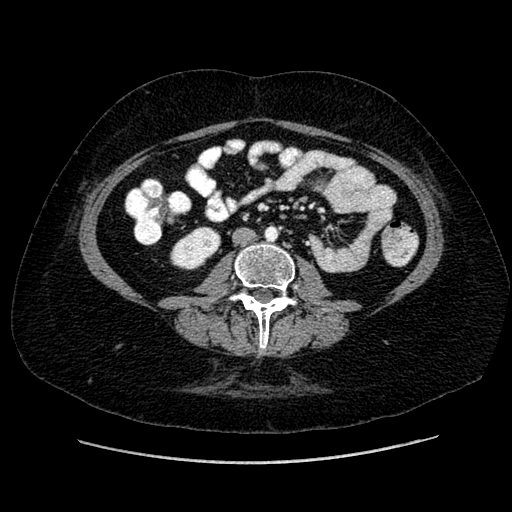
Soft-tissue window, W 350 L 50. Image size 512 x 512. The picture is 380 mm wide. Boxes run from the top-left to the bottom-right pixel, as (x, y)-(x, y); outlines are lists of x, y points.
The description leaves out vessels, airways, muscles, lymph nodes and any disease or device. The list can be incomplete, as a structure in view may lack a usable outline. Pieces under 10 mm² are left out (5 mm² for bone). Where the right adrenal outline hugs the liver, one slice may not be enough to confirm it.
Axial CT image, girl, 13 years old, with intravenous and oral contrast.
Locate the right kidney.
At (172, 227)-(220, 268); about 7.6 cm² on this slice.
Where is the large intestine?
Outline (148, 178) (157, 179) (161, 183) (164, 194) (173, 191) (184, 192) (189, 198) (190, 206) (174, 223) (165, 225) (161, 229) (159, 238) (154, 243) (144, 245) (135, 237) (134, 231) (137, 221) (126, 211) (124, 202) (130, 189); (381, 220)-(418, 267); about 22.5 cm² on this slice.
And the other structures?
Small intestine: outline (238, 138) (244, 143) (242, 149) (224, 157) (212, 170) (215, 185) (229, 197) (240, 199) (261, 186) (274, 172) (268, 163) (255, 167) (248, 161) (249, 148) (261, 140) (285, 147) (294, 146) (303, 152) (318, 149) (353, 158) (371, 170) (381, 184) (390, 186) (396, 195) (393, 215) (377, 231) (366, 265) (350, 272) (325, 271) (318, 265) (308, 235) (313, 234) (328, 248) (348, 248) (364, 225) (367, 213) (341, 214) (317, 191) (273, 189) (221, 221) (209, 219) (205, 213) (208, 200) (186, 181) (186, 173) (205, 150); about 59.8 cm² on this slice
Skeleton: outline (240, 294) (251, 296) (256, 301) (264, 304) (268, 303) (275, 298) (281, 297) (288, 298) (294, 302) (288, 303) (282, 309) (273, 311) (270, 314) (267, 342) (264, 348) (261, 348) (259, 345) (259, 322) (255, 312) (252, 309) (246, 309) (243, 302) (239, 298) (231, 298); (236, 245)-(293, 290)
Outer skin contour: outline (200, 69) (227, 70) (248, 76) (300, 70) (348, 76) (389, 94) (424, 126) (475, 195) (510, 276) (509, 297) (497, 338) (483, 371) (474, 382) (404, 415) (377, 419) (357, 427) (291, 435) (244, 435) (160, 427) (104, 413) (43, 381) (27, 367) (12, 331) (12, 298) (30, 234) (58, 175) (93, 125) (120, 98) (156, 78)